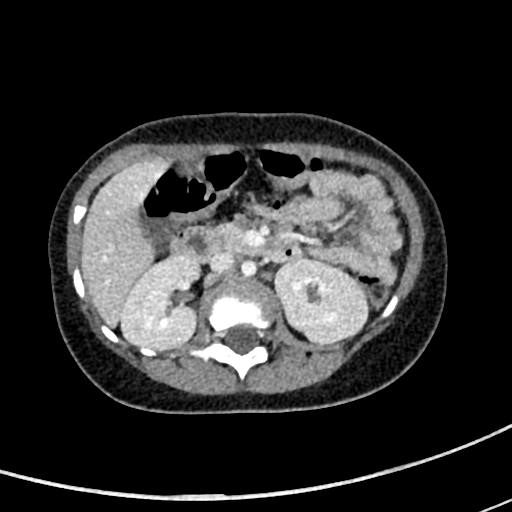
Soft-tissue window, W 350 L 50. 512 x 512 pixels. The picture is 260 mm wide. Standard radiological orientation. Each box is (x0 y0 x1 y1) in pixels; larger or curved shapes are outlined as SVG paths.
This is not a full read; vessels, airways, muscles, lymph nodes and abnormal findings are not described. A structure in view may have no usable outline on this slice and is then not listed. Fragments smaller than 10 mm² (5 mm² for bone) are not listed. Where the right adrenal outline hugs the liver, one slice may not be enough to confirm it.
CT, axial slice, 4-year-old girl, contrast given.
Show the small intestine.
Outline M331 168L367 173L385 183L397 210L403 240L400 250L390 258L398 266L392 284L377 275L352 271L346 266L313 259L303 253L304 246H359L358 233L371 227L372 216L366 205L349 193L339 192L344 211L323 227L305 233L298 224L293 230L277 234L280 240L293 239L298 245H268L266 239L270 229L266 224L244 230L232 222L245 202L267 206L271 203L273 190L267 176L293 180L301 173H317Z with a hole M306 183L311 186V197L293 193Z.
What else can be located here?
Spinal canal: (226 327 258 355)
Liver: outline M154 159L171 162L149 188L137 213L151 246L152 259L125 296L117 324L109 327L92 301L84 280L81 250L86 219L98 192L111 178L133 164Z
Gallbladder: (176 156 203 175)
Pancreas: (217 223 243 238)
Duodenum: outline M191 226L211 227L252 248L279 245L295 246L301 251V255L297 259L280 264L264 255H238L220 250L216 251L205 263H200L191 255L172 253L170 251V242L173 235Z
Large intestine: outline M232 150H240L245 154L248 162L246 174L235 184L230 195L217 205L209 221L175 230L168 241V253L154 261L152 244L139 217L151 188L171 167L181 177L193 176L204 169L206 157Z; (257 148 323 178); outline M357 274L374 276L379 278L390 287L389 295L385 303L379 310H373L368 304L366 295L362 287L355 279V276Z
Right kidney: outline M177 254L191 257L199 265L200 272L196 279L171 290L164 314L169 317L174 308L189 307L196 315L195 329L191 337L178 347L156 349L135 345L126 339L121 325L126 299L148 269Z
Left kidney: outline M303 259L333 266L359 286L367 303V317L356 334L332 343L318 344L289 324L276 292L275 277L281 267Z
Skeleton: (74 206 85 223); (74 270 84 296); (102 326 117 341); (141 348 153 355); outline M218 343L228 347L233 352L241 356L247 354L256 347H262L265 350L267 356L264 361L252 365L246 371L243 377H241L238 371L232 365L226 362L218 361L211 356L205 359L202 356L193 353L195 351H202Z; (210 297 267 330); (384 297 397 315)
Outer skin contour: outline M209 112H305L338 120L370 134L393 149L429 188L445 230V300L438 325L426 348L413 365L392 383L360 399L319 409L176 414L145 411L120 403L102 392L80 369L60 333L52 298L48 235L60 194L77 169L95 151L120 134L163 117Z